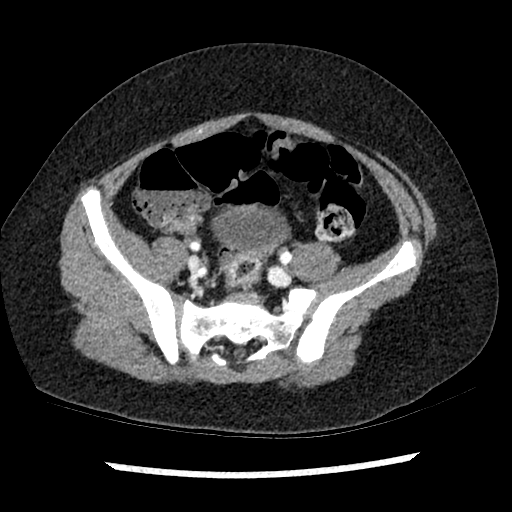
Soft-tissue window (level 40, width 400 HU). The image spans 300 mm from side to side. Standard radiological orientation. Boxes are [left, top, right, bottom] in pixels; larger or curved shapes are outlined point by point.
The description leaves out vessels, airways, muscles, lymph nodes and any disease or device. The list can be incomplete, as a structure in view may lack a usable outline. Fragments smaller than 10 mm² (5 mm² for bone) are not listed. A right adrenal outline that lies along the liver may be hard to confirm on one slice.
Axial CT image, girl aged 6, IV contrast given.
Outlined structures:
- Large intestine: outline 257,128 278,129 321,144 328,155 328,168 311,181 301,184 275,174 280,189 280,201 275,207 262,204 216,206 212,202 195,235 163,233 134,211 131,193 136,186 138,166 151,152 162,146 175,151 180,144 224,130 247,133; outline 220,246 226,246 238,252 229,263 228,268 226,270 221,266 218,259 217,250; outline 331,177 339,177 346,181 363,196 367,204 367,215 363,225 356,234 342,242 324,241 314,236 318,195 326,180
- Urinary bladder: outline 239,206 260,206 276,212 286,220 290,232 289,238 280,245 262,252 243,251 219,241 210,229 210,218 219,212
- Rectum: outline 268,252 272,253 265,262 256,283 246,287 233,287 230,285 229,268 236,256 241,253 257,255
- Small intestine: outline 328,142 341,144 355,157 361,167 363,182 359,187 340,175 333,174 323,180 317,193 308,193 305,190 306,185 322,176 331,167 331,157 329,150 326,146
- Bones: outline 91,189 99,193 100,207 108,233 123,258 134,271 148,281 161,286 170,295 174,306 178,345 177,360 173,363 167,359 154,336 141,296 95,243 81,199; outline 305,289 313,290 315,297 302,315 301,323 293,332 289,343 285,347 268,352 261,359 249,359 268,344 268,340 260,335 240,343 225,334 216,334 208,338 197,353 192,353 181,340 180,325 186,300 199,308 210,308 226,302 249,304 279,317 285,312 284,302 288,302 289,293; [212, 354, 225, 365]; outline 407,241 411,243 414,250 415,264 402,272 377,281 345,301 336,312 330,324 321,356 310,362 303,361 296,352 297,347 304,330 311,322 312,315 320,303 333,294 352,290 368,282 385,268
- Skin surface: outline 244,42 305,46 354,60 401,90 435,125 463,170 493,251 498,301 493,327 485,345 465,367 405,407 362,425 287,437 154,425 52,397 30,375 1,298 1,224 66,132 115,87 175,56 201,48